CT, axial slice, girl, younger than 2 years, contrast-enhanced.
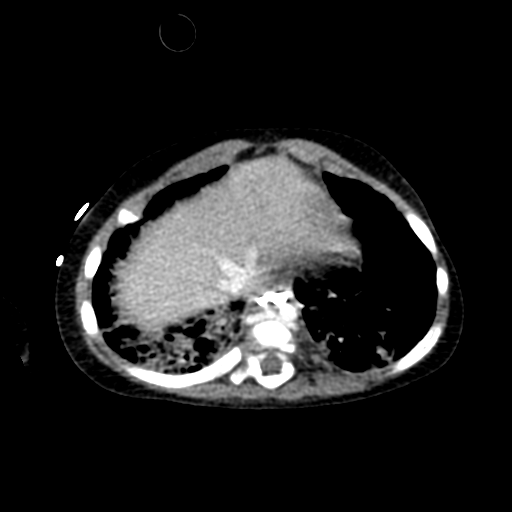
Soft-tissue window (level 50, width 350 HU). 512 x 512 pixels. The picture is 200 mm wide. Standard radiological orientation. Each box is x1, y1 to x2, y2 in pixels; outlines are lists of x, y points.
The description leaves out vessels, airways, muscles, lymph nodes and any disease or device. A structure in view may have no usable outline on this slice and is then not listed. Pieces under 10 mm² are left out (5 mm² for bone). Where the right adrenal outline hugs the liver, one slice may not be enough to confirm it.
On this slice:
[{"structure": "right lung", "location": ["x1=93 y1=264 x2=109 y2=325", "x1=105 y1=230 x2=128 y2=259", "outline [223, 167, 225, 168, 225, 170, 219, 176, 213, 179, 200, 182, 194, 190, 175, 197, 155, 214, 147, 213, 148, 207, 154, 197, 168, 187, 183, 182, 185, 180, 207, 174, 209, 172]"]},
{"structure": "liver", "location": ["outline [273, 154, 291, 158, 320, 186, 351, 234, 359, 256, 348, 258, 320, 254, 310, 257, 280, 271, 257, 289, 160, 327, 147, 326, 135, 320, 121, 303, 118, 276, 124, 259, 138, 239, 166, 214, 226, 176, 240, 163]"]},
{"structure": "esophagus", "location": ["x1=249 y1=286 x2=295 y2=311"]},
{"structure": "spinal canal", "location": ["x1=259 y1=352 x2=282 y2=373"]},
{"structure": "left lung", "location": ["x1=305 y1=313 x2=319 y2=331", "outline [383, 197, 393, 205, 393, 210, 406, 222, 431, 257, 435, 268, 435, 308, 426, 331, 403, 354, 399, 355, 397, 347, 386, 339, 386, 328, 377, 326, 375, 333, 379, 340, 372, 347, 378, 359, 369, 359, 362, 368, 349, 369, 342, 365, 344, 353, 341, 347, 346, 337, 333, 329, 326, 306, 340, 303, 356, 316, 360, 314, 357, 306, 364, 288, 346, 293, 352, 277, 362, 278, 368, 268, 367, 243, 359, 235, 355, 223, 364, 206, 375, 204]"]},
{"structure": "skeleton", "location": ["x1=81 y1=302 x2=97 y2=333", "x1=85 y1=247 x2=100 y2=277", "x1=118 y1=209 x2=137 y2=223", "outline [234, 348, 239, 349, 240, 358, 228, 370, 214, 376, 211, 379, 182, 387, 167, 387, 152, 383, 141, 379, 129, 371, 131, 368, 136, 368, 167, 375, 190, 374, 210, 366]", "outline [261, 355, 263, 356, 260, 358, 259, 357, 258, 361, 262, 376, 280, 374, 282, 372, 284, 362, 287, 362, 292, 366, 292, 374, 286, 380, 275, 387, 267, 387, 263, 385, 253, 375, 250, 374, 247, 374, 238, 383, 235, 383, 231, 379, 231, 376, 233, 374, 236, 374, 238, 372, 244, 373, 247, 370, 249, 366, 248, 358, 251, 356, 257, 357]", "x1=253 y1=321 x2=293 y2=351", "outline [437, 327, 439, 328, 439, 334, 428, 351, 412, 364, 402, 369, 398, 369, 396, 367, 398, 363, 432, 329]", "x1=407 y1=214 x2=435 y2=251", "x1=437 y1=268 x2=447 y2=293"]},
{"structure": "outer skin contour", "location": ["outline [260, 126, 312, 127, 346, 134, 374, 148, 402, 175, 423, 204, 459, 285, 462, 325, 452, 353, 432, 373, 398, 389, 356, 401, 311, 408, 239, 410, 203, 407, 129, 397, 98, 385, 70, 358, 60, 338, 55, 316, 58, 264, 78, 219, 126, 169, 144, 156, 206, 132]"]}]